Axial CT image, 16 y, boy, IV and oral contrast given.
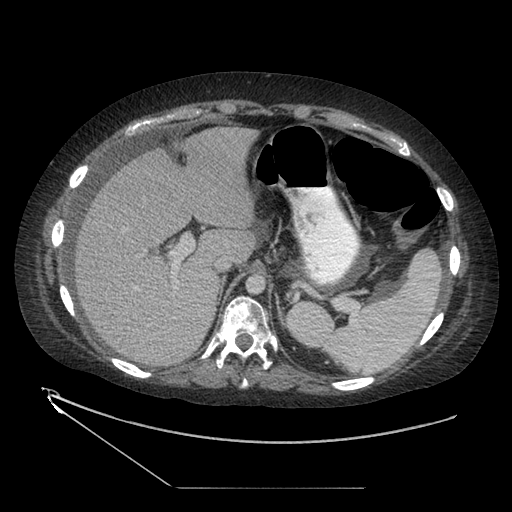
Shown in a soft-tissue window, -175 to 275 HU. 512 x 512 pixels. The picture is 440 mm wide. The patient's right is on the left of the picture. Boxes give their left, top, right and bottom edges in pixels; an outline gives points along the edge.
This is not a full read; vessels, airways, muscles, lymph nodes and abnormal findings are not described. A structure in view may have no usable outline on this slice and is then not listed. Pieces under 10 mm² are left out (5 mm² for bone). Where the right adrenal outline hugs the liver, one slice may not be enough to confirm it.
Structures:
Spinal canal: left=234, top=333, right=253, bottom=350
Liver: outline (218, 126) (250, 128) (258, 133) (244, 161) (244, 175) (252, 204) (251, 228) (255, 248) (248, 257) (224, 272) (211, 323) (193, 353) (170, 365) (134, 361) (108, 345) (84, 315) (75, 277) (75, 247) (80, 227) (95, 195) (125, 164) (154, 148) (170, 148) (178, 153) (187, 137); 230.7 cm²
Spleen: outline (425, 247) (436, 252) (441, 265) (435, 304) (417, 339) (389, 366) (359, 375) (320, 350) (300, 343) (290, 334) (285, 315) (298, 302) (310, 301) (322, 307) (337, 329) (350, 323) (364, 307) (391, 297) (406, 281) (415, 254); 65.7 cm²
Stomach: outline (289, 122) (312, 124) (323, 135) (327, 168) (335, 195) (359, 235) (371, 246) (368, 268) (353, 286) (343, 291) (325, 291) (301, 278) (284, 275) (283, 266) (299, 256) (290, 206) (276, 189) (264, 188) (257, 193) (254, 190) (252, 172) (258, 149) (274, 130); 81.0 cm²
Large intestine: outline (342, 134) (359, 136) (399, 154) (419, 165) (429, 177) (441, 210) (426, 230) (408, 245) (400, 246) (392, 236) (395, 215) (383, 215) (359, 207) (338, 183) (330, 150); 52.7 cm²
Bones: left=51, top=220, right=64, bottom=246; outline (61, 286) (64, 286) (70, 295) (73, 303) (73, 315) (69, 312) (62, 301) (60, 295); outline (85, 165) (88, 169) (83, 179) (78, 185) (75, 187) (71, 187) (69, 181) (70, 177) (75, 170); outline (113, 358) (120, 359) (133, 364) (140, 370) (144, 372) (149, 372) (150, 375) (142, 378) (126, 373) (114, 365) (112, 361); outline (161, 118) (162, 119) (159, 121) (153, 121) (148, 124) (142, 124) (138, 126) (133, 132) (131, 130) (126, 132) (130, 126) (133, 126) (137, 122) (142, 122) (145, 120) (158, 120); outline (242, 296) (254, 300) (261, 306) (266, 316) (266, 330) (275, 336) (277, 341) (275, 349) (268, 340) (263, 344) (266, 351) (265, 358) (271, 362) (265, 369) (263, 367) (265, 361) (255, 351) (246, 357) (231, 351) (224, 357) (223, 365) (219, 368) (216, 360) (222, 356) (221, 352) (226, 345) (224, 340) (208, 356) (202, 357) (212, 338) (220, 330) (227, 306) (234, 299) with a hole (255, 307) (260, 310) (259, 313) (252, 311) with a hole (242, 327) (247, 327) (254, 333) (252, 345) (244, 352) (235, 344) (235, 338) (239, 333) (243, 332); left=332, top=377, right=373, bottom=390; outline (390, 137) (402, 143) (405, 142) (409, 150) (409, 154) (404, 155) (400, 153) (398, 151) (400, 146) (396, 142) (392, 141); outline (440, 313) (443, 314) (443, 319) (439, 327) (432, 336) (421, 345) (419, 343) (426, 328) (431, 321); left=437, top=188, right=453, bottom=210; left=449, top=246, right=460, bottom=274
Skin surface: outline (232, 71) (309, 76) (373, 94) (420, 122) (457, 162) (489, 221) (499, 270) (499, 295) (493, 323) (478, 352) (463, 370) (430, 387) (341, 409) (263, 405) (212, 407) (181, 399) (158, 399) (113, 385) (60, 363) (37, 343) (18, 303) (14, 253) (24, 209) (52, 158) (86, 121) (133, 92) (187, 76)